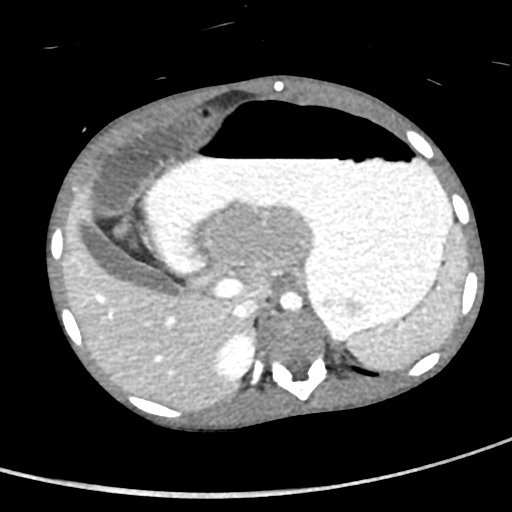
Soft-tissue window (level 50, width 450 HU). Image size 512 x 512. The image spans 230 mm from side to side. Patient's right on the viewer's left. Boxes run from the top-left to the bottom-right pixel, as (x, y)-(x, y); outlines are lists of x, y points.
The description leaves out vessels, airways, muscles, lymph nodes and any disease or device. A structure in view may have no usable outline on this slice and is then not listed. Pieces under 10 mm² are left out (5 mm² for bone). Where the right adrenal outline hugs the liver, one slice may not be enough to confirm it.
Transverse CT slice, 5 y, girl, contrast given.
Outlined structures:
Liver: outline (88, 182) (87, 212) (91, 218) (78, 215) (73, 221) (73, 231) (88, 258) (110, 278) (163, 296) (211, 298) (238, 294) (246, 285) (243, 275) (262, 276) (267, 280) (269, 291) (263, 298) (244, 300) (233, 308) (231, 313) (244, 319) (245, 324) (218, 344) (211, 359) (211, 370) (216, 377) (226, 382) (237, 382) (231, 394) (196, 409) (161, 403) (120, 386) (92, 356) (68, 299) (64, 278) (68, 215) (72, 203)
Gallbladder: outline (81, 217) (92, 222) (108, 240) (125, 254) (172, 279) (181, 288) (181, 294) (175, 296) (159, 293) (125, 283) (106, 273) (89, 256) (77, 237) (74, 224)
Small bowel: outline (206, 106) (222, 108) (214, 123) (191, 149) (158, 173) (125, 209) (110, 216) (99, 215) (91, 209) (93, 173) (108, 152) (141, 130); outline (234, 206) (294, 213) (303, 222) (308, 234) (308, 246) (303, 257) (293, 263) (266, 266) (225, 263) (212, 257) (204, 247) (200, 233) (212, 218)
Large bowel: outline (129, 211) (131, 211) (133, 214) (134, 230) (139, 245) (139, 251) (134, 250) (128, 245) (128, 243) (125, 240) (118, 239) (113, 234) (113, 229) (115, 225)
Stomach: outline (262, 98) (330, 104) (372, 118) (411, 144) (437, 176) (451, 205) (452, 222) (433, 284) (418, 304) (403, 316) (356, 331) (344, 339) (336, 339) (313, 310) (304, 283) (303, 266) (311, 249) (309, 228) (296, 212) (287, 207) (233, 202) (205, 218) (198, 225) (194, 239) (207, 265) (192, 275) (174, 274) (158, 256) (143, 211) (148, 188) (163, 172) (192, 151) (233, 107) (246, 100)
Duodenum: (187, 271)-(214, 289)
Right kidney: (213, 333)-(253, 380)
Right adrenal: (244, 319)-(256, 341)
Vertebral canal: (287, 352)-(309, 374)
Pancreas: (287, 267)-(303, 289)
Spleen: outline (454, 226) (458, 226) (463, 234) (466, 259) (460, 305) (453, 329) (441, 343) (400, 369) (379, 370) (364, 364) (350, 352) (347, 340) (355, 334) (393, 327) (420, 306) (438, 279) (446, 242)
Bone: (51, 229)-(62, 259); (62, 309)-(81, 345); outline (131, 396) (152, 401) (165, 406) (171, 410) (179, 412) (179, 415) (174, 417) (168, 417) (144, 411) (130, 401) (129, 398); (252, 360)-(262, 383); outline (319, 357) (324, 363) (326, 371) (325, 376) (304, 400) (301, 400) (285, 388) (283, 388) (273, 378) (272, 365) (274, 362) (278, 362) (291, 374) (291, 380) (293, 382) (306, 381) (309, 378) (308, 371) (310, 367) (314, 361); (407, 131)-(432, 157); (409, 353)-(439, 375); (452, 194)-(468, 223); (462, 272)-(477, 313)
Body surface (skin): outline (276, 75) (314, 78) (364, 92) (404, 116) (435, 143) (465, 189) (479, 233) (484, 286) (477, 317) (460, 348) (439, 372) (409, 391) (366, 407) (301, 415) (221, 432) (186, 431) (152, 423) (121, 404) (91, 376) (61, 328) (46, 267) (46, 236) (54, 202) (70, 166) (83, 147) (99, 130) (122, 114) (178, 92)